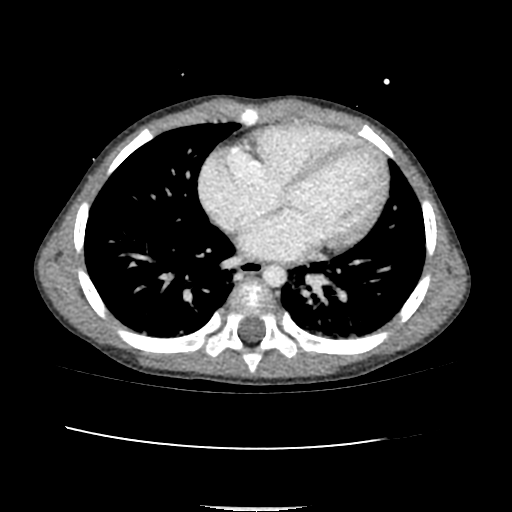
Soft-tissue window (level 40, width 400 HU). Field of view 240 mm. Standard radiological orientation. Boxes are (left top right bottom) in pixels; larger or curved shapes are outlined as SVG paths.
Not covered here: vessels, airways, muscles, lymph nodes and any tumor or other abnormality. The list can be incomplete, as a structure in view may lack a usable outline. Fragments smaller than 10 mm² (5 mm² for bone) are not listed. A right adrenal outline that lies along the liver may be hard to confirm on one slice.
Axial CT, 3-year-old girl, contrast-enhanced.
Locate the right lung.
Outline M199 124L236 125L204 157L195 180L197 200L208 222L233 247V252L217 263L219 271L228 274L225 284L229 292L199 326L196 323L189 328L177 329L174 325L164 331L155 321L154 330L139 325L131 327L109 308L88 272L84 243L90 209L109 178L131 154L165 132Z with a hole M145 240L150 254L158 263L141 262L140 268L127 271L125 267L129 259L116 256L126 250L144 253Z with a hole M208 245L213 251L203 260L193 256Z with a hole M169 269L180 273L162 297L157 293L161 283L155 276Z with a hole M186 273L195 282L193 293L197 314L181 301L178 293Z with a hole M139 283H145L149 288L133 296L131 291Z; about 43.8 cm² on this slice.
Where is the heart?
Outline M283 121L319 123L349 132L373 145L383 156L387 167V196L371 227L350 246L324 258L278 261L252 255L222 230L199 197L202 167L220 144L242 130Z; about 46.3 cm² on this slice.
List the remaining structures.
Esophagus: (238 260 263 273)
Spinal canal: (240 318 263 341)
Left lung: (282 287 309 313); (328 300 344 321); outline M392 164L409 185L421 211L423 262L419 276L405 298L391 309L385 308L382 303L378 311L370 307L368 311L378 321L366 325L365 321L348 312L346 307L350 293L343 284V274L345 269L368 264L374 259L358 256L340 265L334 260L359 244L382 217L390 199Z with a hole M390 262L394 264L390 272H371L375 267Z with a hole M378 275L384 279L378 284L362 286L355 282Z; about 16.1 cm² on this slice
Skeleton: (74 204 87 249); outline M79 272H83L88 277L97 292L103 305L102 316L94 310L88 301L80 284L78 276Z; outline M144 130H147L150 133L151 137L134 149L114 169L110 171V166L117 155Z; outline M216 313L219 315V325L207 333L203 338V343L197 349L192 351L169 353L146 351L129 344L119 333L121 330L151 338H178L196 332L202 328Z; outline M232 314H239L242 317L237 324V336L241 342V347L238 349L225 347L216 355H211L206 350L208 341L223 331L228 321V317Z; (242 110 257 123); (244 285 259 305); (244 354 260 370); outline M267 315L273 317L277 329L295 344L296 351L292 356L288 357L276 347L263 349L260 346L266 334V326L263 317Z; outline M285 314H287L300 329L309 334L322 338L331 340H353L381 333H384L385 337L377 345L361 353L338 354L307 351L300 345L297 339L284 328L282 321Z; outline M364 126H367L384 141L390 149L392 154L391 155L387 154L368 139L359 134V132Z; outline M425 277L429 278V282L422 300L414 312L406 320H402L401 312L404 304L418 284Z; (422 202 436 252)
Outer skin contour: outline M208 95L320 98L357 110L394 133L429 180L467 263V297L449 325L420 348L370 373L340 381L273 387L234 386L148 375L115 361L66 328L45 303L34 271L38 250L52 224L95 159L124 130L158 110Z